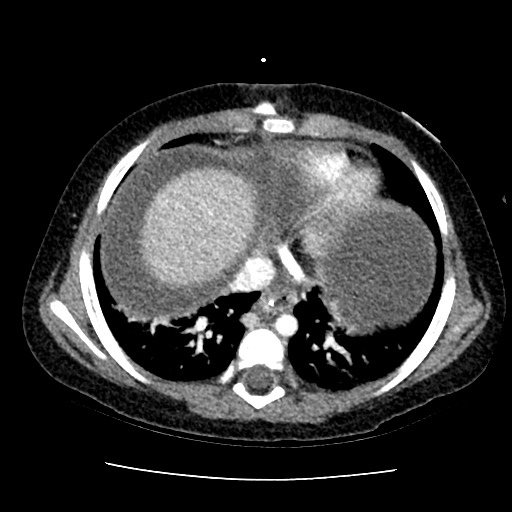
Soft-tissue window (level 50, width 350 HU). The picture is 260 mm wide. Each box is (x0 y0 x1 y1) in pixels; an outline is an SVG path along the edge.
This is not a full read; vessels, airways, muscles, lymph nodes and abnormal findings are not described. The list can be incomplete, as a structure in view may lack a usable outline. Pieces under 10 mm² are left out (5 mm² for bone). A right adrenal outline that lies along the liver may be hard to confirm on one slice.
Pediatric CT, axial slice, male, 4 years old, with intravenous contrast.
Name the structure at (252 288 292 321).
Esophagus.
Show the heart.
Outline M291 141L352 142L367 150L379 169L380 181L375 194L344 228L334 245L314 256L307 252L298 234L301 188L283 154L284 145Z.
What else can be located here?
- Spinal canal: (248 368 269 389)
- Right lung: outline M97 269L103 282L102 296L109 303V307L124 318L128 327L131 324L134 326L132 331L135 334L139 332L148 334L152 338L161 333L166 335L172 334L175 336V340L185 339L184 342L176 344L170 350L171 353L177 350L189 351L181 363L177 366H174L172 363L167 371L162 373L158 365L147 366L140 363L124 348L114 334L102 310L101 298L97 288Z; (185 355 209 376); outline M206 341H211L212 347L214 345L220 346L222 344H226L233 351V356L222 369L218 370L212 365L210 354L204 348V344Z; outline M252 293H255L256 297L249 304L248 308L245 311L239 313L234 320L243 329V332L239 340L235 343L231 340H228L225 337L226 334L223 331H219L216 329V325L219 320L213 319L212 314L220 309V299L226 298L233 294Z with a hole M229 307H232L236 311V314L231 318H227L225 316V311Z
- Left lung: outline M347 338L354 340L358 344L364 342L366 345H380L385 353L387 362L383 366L381 365L375 370H372L370 368L372 362L366 354L365 348L362 346L355 353L351 351L340 341V339Z; outline M375 146L394 156L411 173L415 181L421 187L433 213L436 225L435 233L418 211L409 203L401 201L393 195L388 186L382 164L373 150Z; outline M439 272L440 280L438 287V297L435 304V308L425 330L418 341L404 356L399 359L394 357L393 355L396 356L404 347L398 341L394 344H389L388 341L385 340V336L400 330H406L417 321L426 309V306L434 293V290L437 285V275Z
- Liver: outline M206 166L235 170L251 182L258 203L253 236L235 264L208 285L189 291L160 287L146 275L138 258L137 240L142 218L164 181L184 170Z
- Bones: outline M55 301H58L65 306L78 327L105 356L104 358L98 356L62 319L54 313L50 305Z; outline M83 252L87 255L89 260L97 300L105 323L126 360L134 370L144 378V380L132 375L111 356L94 329L85 307L79 280V263Z; outline M144 143H146L144 147L114 188L105 206L98 212V202L100 194L109 175L129 152Z; (222 366 233 381); outline M237 383L242 384L244 389L251 396H266L277 386L283 390V394L269 403L257 408L234 391L233 388Z; (239 329 282 368); (264 120 293 131); outline M451 278L453 279L455 285L453 301L448 316L437 339L423 359L405 377L388 389L383 391L381 390L398 375L405 362L421 341L436 312L444 287L447 281Z; outline M413 163H415L426 175L440 197L447 224L445 233L440 228V225L438 223L428 196L417 176Z
- Skin surface: outline M229 82L316 83L350 90L407 114L439 141L465 178L477 202L505 289V310L497 338L485 366L472 382L367 433L318 441L250 442L191 435L135 421L62 385L39 364L24 333V291L54 210L80 161L107 131L143 106L191 88Z